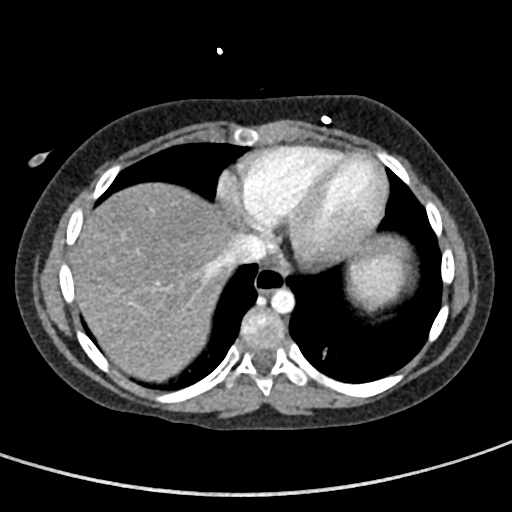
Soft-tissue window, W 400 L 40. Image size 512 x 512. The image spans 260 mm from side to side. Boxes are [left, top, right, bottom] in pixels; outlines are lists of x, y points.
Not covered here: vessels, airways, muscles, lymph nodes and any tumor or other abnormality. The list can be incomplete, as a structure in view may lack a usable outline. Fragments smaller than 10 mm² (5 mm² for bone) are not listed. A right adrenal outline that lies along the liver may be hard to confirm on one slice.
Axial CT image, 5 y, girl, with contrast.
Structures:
| Organ or tissue | Where |
|---|---|
| Liver | outline 143,184 165,184 191,192 222,208 247,229 238,248 235,265 213,305 203,344 181,368 163,380 132,377 113,363 80,309 74,282 76,245 88,218 113,195; outline 380,232 393,233 407,241 412,249 411,256 407,259 388,251 377,250 366,253 350,263 347,261 347,259 367,238; about 65.4 cm² on this slice |
| Right lung | outline 193,143 230,144 245,149 220,172 212,197 206,197 190,187 179,184 169,191 164,181 143,181 104,196 116,177 129,166 172,146; outline 252,264 257,267 253,279 256,297 242,316 235,339 220,362 210,372 192,383 178,385 180,378 188,374 208,351 216,320 216,310 224,290 242,266; about 18.6 cm² on this slice |
| Heart | outline 271,146 364,153 382,165 388,186 383,214 357,247 335,265 314,269 288,263 221,200 218,193 221,173 243,155; about 40.1 cm² on this slice |
| Spinal canal | [252, 348, 275, 372] |
| Esophagus | [255, 267, 284, 292]; about 1.6 cm² on this slice |
| Left lung | outline 390,172 421,204 437,240 441,256 441,301 425,342 403,366 371,381 340,381 317,369 290,335 290,317 296,298 286,279 293,275 336,272 340,277 343,300 357,320 373,326 390,320 396,314 396,310 419,287 421,261 415,245 405,235 382,227 390,194; [380, 270, 389, 279]; about 34.9 cm² on this slice |
| Stomach | outline 374,252 386,252 408,262 412,269 412,279 393,304 380,311 371,312 359,307 351,300 347,288 347,272 352,263; about 7.9 cm² on this slice |
| Skeleton | [59, 265, 73, 301]; [67, 210, 82, 244]; outline 78,332 85,335 103,356 107,363 107,370 104,370 99,367 87,354 78,339; [93, 167, 118, 197]; outline 233,346 235,347 238,353 237,359 229,368 228,372 222,380 209,389 181,401 164,402 158,399 161,396 171,394 187,388 205,378 223,361; [232, 127, 259, 145]; [236, 354, 255, 374]; [243, 316, 262, 333]; [257, 380, 271, 395]; outline 293,344 318,373 335,382 357,385 389,377 401,377 387,389 365,397 348,395 338,391 328,385 318,382 305,371 304,375 306,379 301,385 294,382 284,371 276,374 271,372 276,363 277,351 279,349 283,350 286,359 296,368 300,366 290,356 290,349; [378, 154, 408, 182]; [426, 203, 441, 234]; [430, 307, 447, 340]; [442, 250, 454, 282] |
| Outer skin contour | outline 331,94 370,98 411,123 455,175 481,219 493,258 493,297 483,333 458,373 428,398 382,419 340,427 278,431 212,430 118,411 90,400 67,384 49,366 32,341 20,315 14,280 18,246 26,222 62,163 105,125 148,106 193,98 |